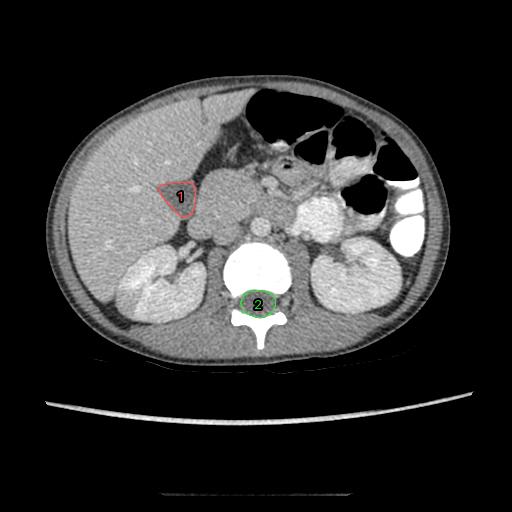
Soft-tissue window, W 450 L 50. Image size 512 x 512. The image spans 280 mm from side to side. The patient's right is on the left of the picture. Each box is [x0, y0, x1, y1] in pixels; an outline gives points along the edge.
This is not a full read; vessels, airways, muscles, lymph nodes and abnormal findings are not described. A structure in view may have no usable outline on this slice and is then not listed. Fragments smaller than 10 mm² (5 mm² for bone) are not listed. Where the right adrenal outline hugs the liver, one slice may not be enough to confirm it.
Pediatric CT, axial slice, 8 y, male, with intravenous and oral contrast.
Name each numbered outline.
1: gallbladder
2: vertebral canal
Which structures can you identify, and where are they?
- Liver: outline 251,88 255,90 246,105 230,120 219,125 219,133 191,175 184,180 164,181 156,186 159,197 178,218 175,231 161,243 139,254 119,278 112,297 105,302 99,300 78,274 68,234 72,193 88,160 116,131 152,110 193,98 204,101 212,95
- Right kidney: outline 165,245 175,250 175,267 181,271 188,264 203,262 203,293 198,306 183,317 165,322 140,321 123,314 116,305 118,284 140,257
- Gallbladder: [158, 181, 195, 217]
- Duodenum: [186, 213, 223, 239]; [263, 204, 294, 227]
- Pancreas: outline 224,169 246,175 262,189 263,200 261,204 243,221 228,222 220,212 214,210 196,212 196,201 203,182 212,173
- Vertebral canal: [240, 290, 275, 317]
- Large bowel: outline 268,88 323,98 344,107 345,110 325,129 312,129 298,136 291,143 281,138 268,143 244,115 254,94 261,89; outline 376,124 383,127 406,153 418,171 427,195 428,227 425,243 416,256 408,259 395,253 386,238 386,222 392,208 393,190 374,168 381,148 381,138
- Small bowel: outline 349,113 368,121 379,138 379,147 370,169 387,186 390,194 381,224 373,232 328,242 307,241 285,233 284,230 296,217 298,206 292,200 291,188 265,170 265,160 281,154 316,130 329,130
- Left kidney: outline 358,235 371,237 395,258 401,269 401,288 393,299 379,307 359,312 334,311 316,297 310,267 321,254 335,260 340,259 343,256 342,243
- Bone: outline 244,243 264,243 283,254 289,267 291,279 289,287 284,292 275,294 263,289 249,289 238,296 231,294 224,281 224,267 230,255; outline 234,310 259,318 273,315 276,312 280,311 286,317 286,321 283,324 271,325 265,333 263,341 264,346 261,349 258,349 257,339 254,331 245,324 235,326 231,322 232,312
- Body surface (skin): outline 234,75 298,76 351,92 402,121 431,157 441,179 449,211 449,246 445,264 435,288 422,307 407,322 380,340 335,357 236,367 180,365 134,353 109,341 87,325 64,297 48,258 46,217 58,175 76,146 107,118 146,96 191,80